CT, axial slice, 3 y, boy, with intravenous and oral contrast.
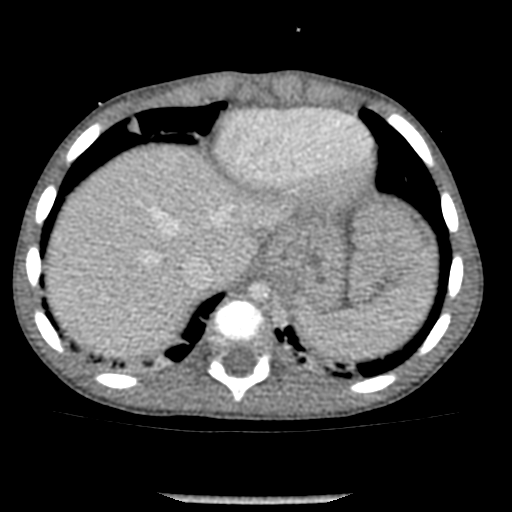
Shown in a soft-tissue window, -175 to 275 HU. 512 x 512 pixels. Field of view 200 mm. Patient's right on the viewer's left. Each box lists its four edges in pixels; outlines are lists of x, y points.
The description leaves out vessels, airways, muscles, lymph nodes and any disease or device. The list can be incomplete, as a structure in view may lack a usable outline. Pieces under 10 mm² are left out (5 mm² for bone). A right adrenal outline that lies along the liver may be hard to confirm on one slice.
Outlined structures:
Spinal canal: left=222, top=346, right=254, bottom=375. Right lung: outline (213, 104) (221, 104) (222, 107) (205, 132) (194, 130) (188, 133) (191, 141) (156, 140) (149, 136) (144, 141) (116, 153) (89, 172) (62, 197) (44, 239) (45, 227) (66, 174) (76, 160) (107, 130) (124, 122) (129, 132) (141, 135) (137, 117) (141, 112) (157, 108) (198, 108); outline (218, 295) (220, 296) (219, 300) (208, 312) (207, 315) (197, 316) (203, 324) (203, 331) (195, 342) (190, 342) (184, 336) (184, 334) (191, 320) (199, 308) (207, 300). The left lung is at outline (363, 110) (371, 111) (390, 126) (425, 167) (439, 197) (439, 209) (447, 232) (450, 258) (435, 317) (424, 336) (398, 363) (369, 374) (363, 373) (360, 366) (383, 362) (402, 352) (424, 329) (440, 293) (442, 253) (439, 236) (424, 214) (406, 198) (382, 186) (379, 178) (381, 147) (360, 116). Heart: outline (262, 102) (328, 105) (353, 112) (376, 147) (375, 164) (369, 176) (349, 195) (325, 208) (281, 203) (241, 186) (214, 161) (208, 139) (214, 123) (225, 110). Liver at outline (152, 143) (199, 145) (216, 169) (234, 185) (296, 211) (271, 232) (243, 272) (224, 285) (201, 293) (194, 300) (181, 329) (165, 348) (140, 359) (106, 358) (78, 346) (54, 318) (44, 281) (46, 251) (60, 211) (71, 193) (116, 156). Spleen at outline (430, 245) (435, 247) (437, 256) (433, 298) (420, 325) (404, 343) (375, 357) (352, 362) (330, 359) (309, 344) (293, 313) (292, 297) (296, 292) (317, 314) (360, 306) (396, 284) (418, 263). Stomach: outline (307, 214) (334, 220) (345, 237) (343, 299) (336, 308) (323, 312) (317, 311) (297, 289) (253, 265) (260, 251) (287, 220). Small intestine: outline (371, 198) (395, 201) (410, 209) (425, 230) (425, 245) (414, 264) (400, 277) (373, 297) (352, 304) (347, 297) (351, 218) (356, 206). Bones at left=26, top=247, right=40, bottom=285; left=35, top=186, right=55, bottom=223; left=35, top=312, right=62, bottom=351; left=66, top=124, right=100, bottom=161; left=96, top=373, right=136, bottom=388; outline (264, 355) (268, 356) (267, 362) (269, 369) (267, 375) (262, 380) (250, 386) (238, 400) (234, 398) (232, 391) (224, 383) (215, 378) (209, 372) (211, 364) (215, 360) (219, 362) (224, 372) (228, 376) (235, 378) (244, 378) (253, 373) (254, 368) (258, 363) (259, 359); left=215, top=300, right=262, bottom=339; left=351, top=375, right=394, bottom=393; outline (393, 114) (402, 117) (421, 136) (429, 150) (432, 159) (431, 165) (427, 163) (418, 154) (407, 139) (388, 121) (388, 118); left=420, top=314, right=449, bottom=353; left=441, top=193, right=458, bottom=231; left=449, top=256, right=462, bottom=296. Skin surface: outline (273, 70) (309, 71) (369, 88) (400, 106) (427, 134) (451, 177) (479, 254) (482, 297) (470, 331) (451, 356) (415, 390) (389, 405) (339, 419) (260, 423) (149, 417) (114, 409) (84, 397) (59, 379) (39, 358) (24, 335) (14, 304) (12, 279) (16, 246) (28, 203) (42, 173) (69, 134) (94, 110) (117, 96) (197, 74).